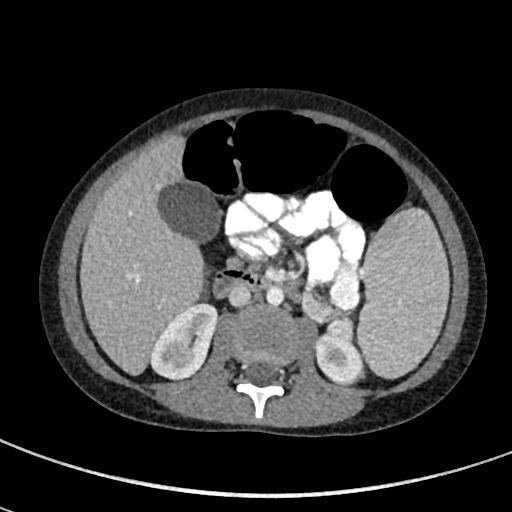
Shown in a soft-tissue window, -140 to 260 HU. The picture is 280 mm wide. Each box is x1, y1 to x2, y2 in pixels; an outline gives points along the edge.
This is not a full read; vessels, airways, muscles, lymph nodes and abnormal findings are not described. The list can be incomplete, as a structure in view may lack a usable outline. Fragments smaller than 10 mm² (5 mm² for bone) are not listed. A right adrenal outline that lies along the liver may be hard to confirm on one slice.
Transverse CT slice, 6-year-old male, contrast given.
Outlined structures:
| Organ or tissue | Where |
|---|---|
| Liver | outline [176, 134, 183, 137, 178, 164, 180, 176, 158, 188, 153, 212, 170, 234, 199, 249, 201, 289, 197, 299, 164, 326, 143, 371, 130, 375, 100, 347, 88, 323, 80, 277, 83, 243, 94, 210, 113, 183, 140, 158]; 52.6 cm² |
| Right kidney | outline [199, 304, 209, 304, 216, 311, 215, 325, 203, 362, 191, 375, 180, 379, 172, 379, 158, 373, 152, 367, 151, 362, 155, 344, 160, 335, 174, 318]; 10.1 cm² |
| Gallbladder | outline [174, 181, 186, 181, 202, 187, 217, 204, 221, 221, 218, 231, 208, 241, 197, 243, 183, 239, 172, 233, 158, 217, 155, 211, 158, 192, 164, 185]; 9.4 cm² |
| Large intestine | outline [268, 109, 290, 110, 341, 126, 349, 135, 346, 149, 354, 144, 369, 144, 386, 153, 406, 176, 408, 191, 405, 201, 383, 219, 371, 222, 355, 219, 334, 198, 331, 190, 333, 167, 314, 187, 289, 195, 244, 190, 237, 197, 220, 197, 182, 176, 182, 150, 194, 129, 215, 118, 233, 122, 245, 112]; 48.1 cm² |
| Duodenum | outline [233, 264, 248, 272, 264, 276, 271, 281, 295, 285, 300, 292, 299, 303, 289, 297, 285, 291, 277, 285, 270, 285, 263, 289, 252, 290, 243, 284, 238, 284, 235, 285, 227, 295, 219, 298, 215, 297, 213, 294, 212, 286, 216, 272, 218, 270, 225, 270]; 4.3 cm² |
| Small intestine | outline [319, 190, 328, 190, 337, 207, 359, 223, 366, 235, 356, 271, 359, 302, 350, 314, 354, 321, 351, 339, 327, 331, 326, 323, 316, 322, 301, 307, 307, 275, 304, 246, 320, 234, 317, 229, 299, 239, 286, 241, 271, 259, 253, 262, 238, 256, 225, 232, 229, 205, 245, 193, 305, 198]; 33.6 cm² |
| Left kidney | x1=315 y1=334 x2=365 y2=384; 5.5 cm² |
| Spleen | outline [411, 208, 424, 210, 439, 236, 449, 274, 448, 301, 437, 337, 423, 359, 403, 375, 386, 379, 367, 364, 357, 336, 358, 318, 366, 300, 364, 260, 371, 242, 388, 219]; 35.6 cm² |
| Bones | outline [244, 383, 249, 383, 259, 388, 264, 388, 268, 386, 280, 386, 283, 390, 283, 393, 281, 395, 273, 394, 267, 397, 263, 405, 261, 417, 256, 417, 256, 406, 252, 398, 245, 392, 239, 392, 236, 389, 239, 384] |
| Skin surface | outline [238, 87, 309, 90, 367, 110, 410, 140, 442, 173, 465, 207, 477, 234, 485, 265, 487, 303, 483, 329, 473, 358, 460, 380, 439, 402, 413, 419, 372, 433, 339, 437, 163, 429, 131, 421, 104, 408, 71, 380, 56, 359, 42, 323, 38, 279, 48, 232, 68, 193, 114, 143, 145, 120, 194, 96] |